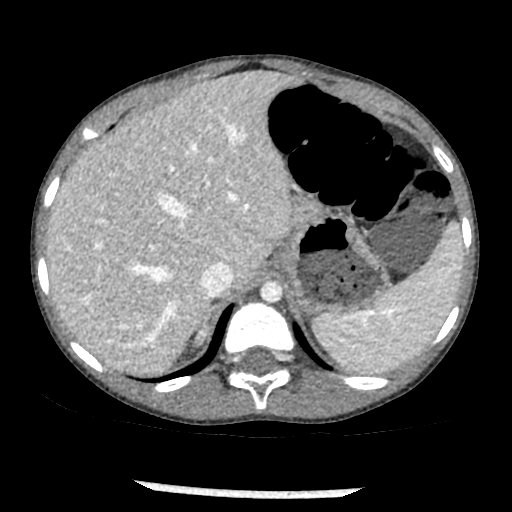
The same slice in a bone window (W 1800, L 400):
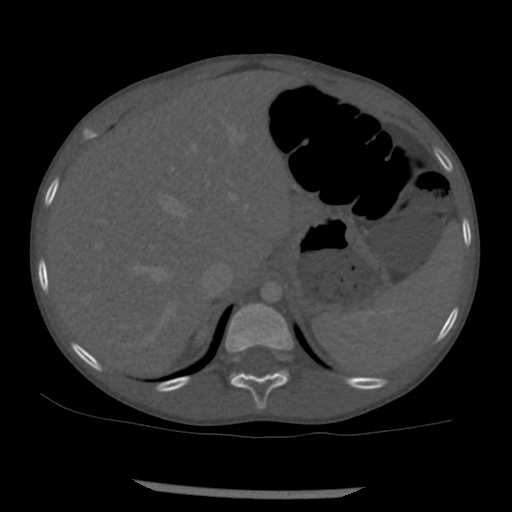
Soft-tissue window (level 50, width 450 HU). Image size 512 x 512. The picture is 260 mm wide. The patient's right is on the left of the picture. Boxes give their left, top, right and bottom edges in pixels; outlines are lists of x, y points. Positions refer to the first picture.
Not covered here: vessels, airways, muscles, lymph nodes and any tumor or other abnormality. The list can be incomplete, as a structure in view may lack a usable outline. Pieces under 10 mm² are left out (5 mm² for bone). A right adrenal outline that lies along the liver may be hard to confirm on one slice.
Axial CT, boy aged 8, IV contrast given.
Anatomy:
Spinal canal: left=241, top=346, right=274, bottom=374. Right lung: outline (227, 308) (230, 309) (230, 313) (223, 328) (221, 340) (217, 346) (215, 354) (209, 362) (198, 371) (186, 375) (171, 376) (174, 373) (195, 364) (205, 356) (214, 338) (214, 333) (216, 331) (216, 327) (218, 325) (220, 317); 1.8 cm². The left lung is at outline (296, 328) (298, 328) (298, 330) (302, 334) (310, 350) (318, 358) (318, 361) (312, 357) (302, 346) (297, 336) (295, 329). Liver at outline (255, 70) (282, 72) (302, 78) (278, 89) (267, 101) (263, 116) (268, 141) (281, 159) (289, 179) (289, 230) (273, 242) (271, 252) (261, 266) (237, 288) (232, 287) (233, 271) (226, 263) (215, 262) (204, 269) (199, 282) (210, 295) (210, 301) (187, 343) (171, 364) (152, 372) (114, 367) (93, 354) (73, 335) (54, 298) (48, 270) (47, 241) (62, 184) (70, 169) (86, 152) (146, 111) (190, 86); 127.6 cm². Spleen: outline (452, 220) (457, 223) (461, 235) (460, 275) (449, 309) (429, 341) (408, 360) (380, 371) (354, 371) (336, 361) (318, 341) (312, 320) (332, 313) (353, 317) (374, 314) (374, 301) (422, 266); 25.7 cm². Stomach at outline (296, 196) (315, 202) (323, 208) (325, 215) (343, 219) (360, 235) (388, 275) (385, 287) (376, 296) (361, 305) (342, 310) (313, 312) (299, 304) (292, 276) (273, 260) (277, 251) (291, 245) (296, 234) (292, 216); 21.1 cm². Large intestine at outline (301, 84) (318, 86) (370, 112) (448, 179) (452, 189) (449, 218) (426, 258) (414, 270) (401, 272) (386, 265) (374, 250) (366, 223) (345, 210) (321, 204) (294, 183) (284, 158) (270, 138) (266, 116) (271, 101) (278, 93); 49.6 cm². Right adrenal gland at left=192, top=311, right=210, bottom=347. The bones are at left=37, top=258, right=48, bottom=293; left=44, top=177, right=59, bottom=206; left=71, top=342, right=102, bottom=371; left=83, top=128, right=97, bottom=139; left=155, top=376, right=190, bottom=392; left=225, top=303, right=293, bottom=352; outline (280, 370) (285, 370) (288, 373) (288, 380) (284, 384) (273, 388) (268, 393) (265, 400) (265, 406) (260, 409) (256, 407) (256, 403) (252, 393) (248, 389) (236, 387) (230, 383) (230, 375) (233, 373) (237, 374) (243, 372) (257, 377) (262, 377); left=344, top=376, right=387, bottom=390; left=434, top=147, right=452, bottom=172; left=434, top=307, right=458, bottom=343; left=461, top=217, right=471, bottom=247. Skin surface: outline (241, 54) (295, 56) (357, 74) (394, 91) (417, 108) (447, 141) (461, 164) (473, 198) (479, 262) (473, 298) (457, 337) (433, 370) (410, 390) (341, 421) (323, 424) (250, 421) (228, 425) (191, 425) (147, 414) (102, 390) (72, 364) (52, 337) (34, 292) (30, 236) (36, 197) (52, 160) (76, 125) (101, 102) (136, 82) (197, 61).